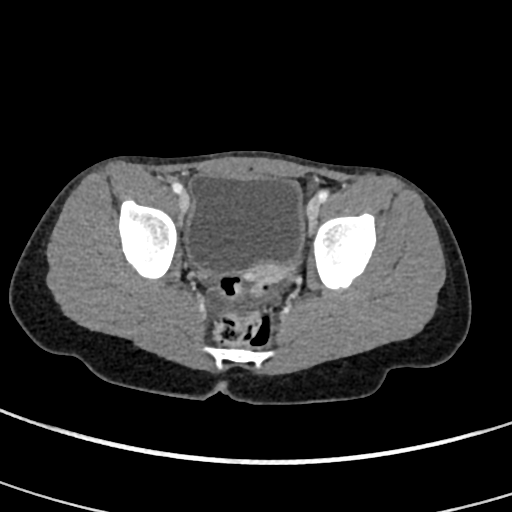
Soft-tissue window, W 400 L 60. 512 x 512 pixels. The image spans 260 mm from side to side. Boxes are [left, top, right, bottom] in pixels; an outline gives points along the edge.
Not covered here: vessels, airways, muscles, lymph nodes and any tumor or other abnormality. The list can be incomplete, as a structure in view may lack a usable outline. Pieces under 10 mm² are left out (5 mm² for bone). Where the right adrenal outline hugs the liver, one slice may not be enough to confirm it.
Axial CT image, female, 5 years old, with contrast.
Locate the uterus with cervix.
At [245, 267, 287, 282]; area 1.4 cm².
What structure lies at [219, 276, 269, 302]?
Large bowel.
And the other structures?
- Bladder: outline 199,173 297,181 302,190 304,220 304,242 297,261 291,266 265,265 233,274 213,273 197,267 187,251 184,228 192,202 188,182; area 27.5 cm²
- Rectum: [213, 305, 271, 349]; area 5.6 cm²
- Bone: outline 128,200 140,206 160,210 170,218 174,225 176,242 173,255 168,268 158,278 141,275 127,260 123,251 119,218 121,206; outline 205,348 226,350 238,349 248,350 251,352 272,353 263,359 258,366 252,360 242,362 222,358 220,361 221,366 219,367 216,364 216,358; outline 365,213 374,219 375,244 371,255 363,271 347,287 329,288 321,280 316,265 314,242 318,230 331,219 360,216
- Body surface (skin): outline 238,150 277,152 332,164 380,168 394,172 420,188 447,220 467,272 471,316 467,333 457,350 439,364 393,372 374,392 362,398 302,405 253,405 224,397 181,399 115,385 99,378 74,359 46,351 25,333 10,306 12,275 36,225 69,181 86,168 117,156 177,157